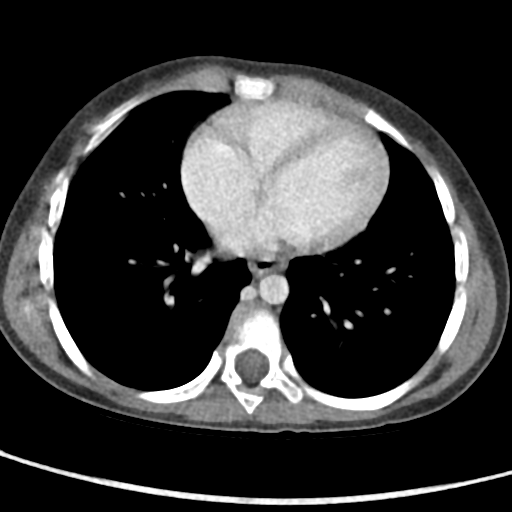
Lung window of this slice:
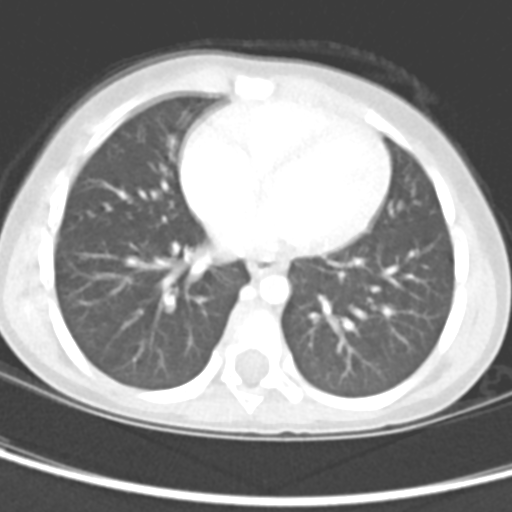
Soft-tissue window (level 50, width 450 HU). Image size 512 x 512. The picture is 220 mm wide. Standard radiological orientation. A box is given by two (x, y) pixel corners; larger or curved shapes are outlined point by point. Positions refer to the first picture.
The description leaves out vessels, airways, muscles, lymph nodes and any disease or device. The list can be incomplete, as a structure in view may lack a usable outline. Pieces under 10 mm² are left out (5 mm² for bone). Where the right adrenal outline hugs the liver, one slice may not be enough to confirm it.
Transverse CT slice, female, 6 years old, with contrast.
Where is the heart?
Outline (260, 100) (291, 101) (328, 110) (361, 125) (381, 144) (388, 167) (384, 193) (367, 221) (341, 242) (306, 253) (249, 250) (215, 233) (192, 208) (182, 181) (182, 159) (191, 136) (216, 112) (234, 104).
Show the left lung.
Outline (384, 137) (412, 155) (433, 185) (453, 249) (453, 295) (435, 346) (408, 377) (379, 393) (345, 397) (319, 389) (304, 378) (284, 338) (280, 319) (292, 292) (288, 278) (290, 263) (297, 258) (325, 258) (368, 230) (390, 185) (392, 165) with a hole (391, 265) (398, 267) (391, 276) (397, 285) (382, 275) with a hole (319, 295) (330, 302) (335, 317) (348, 318) (356, 328) (354, 331) (341, 330) (346, 342) (339, 351) (339, 335) (325, 319) (317, 299).
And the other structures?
Right lung: outline (181, 93) (224, 98) (187, 130) (177, 162) (183, 197) (203, 227) (208, 241) (194, 249) (184, 247) (183, 259) (179, 263) (159, 257) (151, 263) (135, 257) (128, 257) (125, 262) (129, 266) (146, 269) (170, 269) (161, 281) (161, 301) (169, 312) (176, 305) (176, 295) (171, 286) (186, 267) (189, 270) (188, 280) (193, 281) (214, 264) (242, 260) (250, 278) (240, 288) (223, 333) (205, 366) (180, 385) (166, 389) (142, 389) (121, 383) (101, 371) (87, 359) (74, 340) (56, 296) (54, 248) (70, 187) (84, 163) (132, 115)
Spinal canal: (235, 351)-(267, 380)
Esophagus: (250, 254)-(285, 276)
Skeleton: (38, 230)-(52, 285); outline (61, 173) (63, 175) (61, 179) (67, 179) (65, 198) (61, 214) (59, 218) (51, 226) (48, 223) (51, 207) (50, 198) (62, 184) (61, 181) (58, 182) (56, 180); outline (49, 301) (51, 301) (57, 309) (65, 328) (85, 361) (89, 372) (88, 374) (71, 359) (62, 346) (50, 317); outline (135, 102) (136, 103) (101, 132) (96, 138) (97, 142) (86, 150) (90, 141) (97, 133) (97, 130) (95, 128) (97, 126) (108, 120) (116, 110) (123, 109); outline (215, 351) (221, 359) (221, 363) (204, 388) (194, 397) (169, 403) (153, 402) (140, 397) (140, 395) (144, 393) (170, 390) (192, 381) (207, 367); outline (258, 312) (266, 313) (276, 324) (281, 349) (278, 366) (283, 374) (300, 389) (302, 395) (294, 403) (277, 387) (262, 386) (260, 382) (269, 371) (268, 357) (257, 348) (248, 347) (235, 355) (234, 370) (241, 380) (235, 385) (235, 388) (240, 392) (262, 398) (249, 413) (221, 377) (225, 368) (226, 350) (229, 346) (240, 342) (239, 328) (247, 319); (236, 78)-(272, 98); (284, 355)-(297, 377); outline (410, 381) (411, 383) (409, 387) (400, 396) (390, 403) (373, 410) (350, 410) (330, 406) (311, 396) (305, 389) (306, 387) (322, 394) (337, 398) (359, 399) (383, 394); outline (370, 110) (395, 129) (402, 136) (407, 145) (399, 141) (389, 132) (379, 129) (368, 122) (365, 119) (365, 116); (434, 173)-(454, 223); outline (460, 286) (464, 289) (466, 296) (464, 313) (458, 330) (451, 343) (445, 350) (441, 351) (439, 346) (440, 340) (456, 300) (456, 297) (457, 295) (458, 297) (460, 295) (458, 291); (455, 241)-(468, 281)
Outer skin contour: outline (194, 55) (306, 64) (345, 74) (371, 84) (408, 105) (451, 146) (479, 190) (510, 256) (511, 283) (510, 325) (488, 365) (457, 398) (416, 419) (352, 431) (254, 433) (183, 427) (122, 415) (76, 399) (39, 376) (1, 339) (1, 222) (49, 144) (85, 103) (111, 84) (149, 66)